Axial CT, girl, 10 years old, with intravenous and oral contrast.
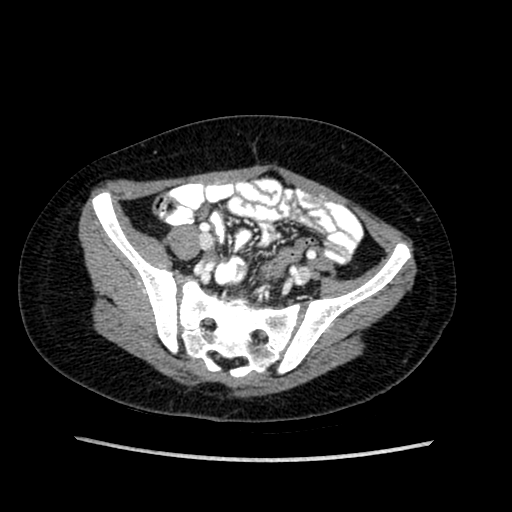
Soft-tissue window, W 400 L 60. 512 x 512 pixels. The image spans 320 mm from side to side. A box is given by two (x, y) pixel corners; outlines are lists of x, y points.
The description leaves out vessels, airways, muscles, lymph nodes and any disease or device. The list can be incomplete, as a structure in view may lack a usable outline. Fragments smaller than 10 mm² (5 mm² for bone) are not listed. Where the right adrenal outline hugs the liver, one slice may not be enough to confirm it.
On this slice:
[{"structure": "large bowel", "location": ["outline (161, 193) (164, 193) (175, 201) (175, 206) (173, 209) (163, 218) (159, 218) (151, 207) (155, 198)", "(195, 204)-(209, 221)", "outline (304, 236) (314, 237) (318, 240) (318, 243) (309, 245) (300, 260) (291, 261) (287, 266) (285, 273) (280, 279) (276, 281) (263, 281) (259, 278) (258, 269) (264, 261) (272, 258) (280, 247) (291, 245) (297, 238)"], "area": "area 7.2 cm²"},
{"structure": "small bowel", "location": ["outline (263, 177) (273, 178) (285, 189) (298, 188) (351, 210) (363, 228) (363, 235) (351, 259) (339, 264) (322, 256) (319, 250) (324, 245) (324, 235) (292, 219) (276, 221) (274, 225) (281, 236) (266, 247) (260, 247) (261, 233) (257, 223) (248, 217) (230, 213) (226, 207) (227, 197) (212, 203) (200, 203) (192, 211) (193, 221) (190, 223) (171, 225) (166, 221) (177, 206) (169, 192) (178, 186) (228, 184)", "outline (216, 209) (219, 210) (223, 222) (224, 240) (222, 244) (218, 243) (215, 230) (209, 218) (209, 215)", "outline (239, 228) (245, 228) (249, 230) (252, 234) (246, 244) (237, 251) (238, 256) (248, 265) (247, 272) (245, 277) (237, 285) (222, 285) (219, 284) (215, 279) (215, 269) (220, 263) (226, 260) (231, 255) (233, 250) (235, 231)"], "area": "area 35.4 cm²"},
{"structure": "bone", "location": ["outline (104, 192) (109, 194) (116, 219) (130, 245) (150, 265) (172, 274) (176, 284) (177, 349) (175, 352) (166, 346) (158, 335) (153, 310) (148, 295) (144, 291) (145, 286) (141, 276) (108, 236) (95, 212) (92, 200)", "outline (188, 281) (194, 281) (208, 296) (225, 303) (242, 300) (247, 307) (255, 310) (280, 310) (299, 305) (296, 323) (278, 358) (262, 371) (253, 369) (236, 377) (230, 373) (231, 370) (250, 364) (244, 355) (229, 357) (208, 349) (205, 355) (219, 368) (211, 371) (201, 357) (189, 354) (182, 336) (185, 329) (180, 323) (182, 287) with a hole (204, 317) (215, 322) (211, 332) (205, 333) (199, 328) (199, 321) with a hole (259, 327) (270, 336) (265, 342) (251, 337) (251, 331)", "outline (399, 243) (407, 247) (410, 256) (395, 275) (382, 288) (338, 314) (299, 363) (287, 371) (280, 372) (278, 369) (284, 354) (299, 329) (310, 302) (339, 297) (362, 286) (385, 265)"]},
{"structure": "body surface (skin)", "location": ["outline (243, 114) (303, 117) (345, 128) (384, 151) (419, 187) (445, 230) (456, 279) (453, 313) (434, 347) (407, 377) (374, 399) (320, 417) (265, 424) (151, 415) (112, 403) (64, 377) (31, 342) (18, 301) (20, 256) (26, 238) (44, 207) (70, 178) (98, 158) (178, 126)"]}]